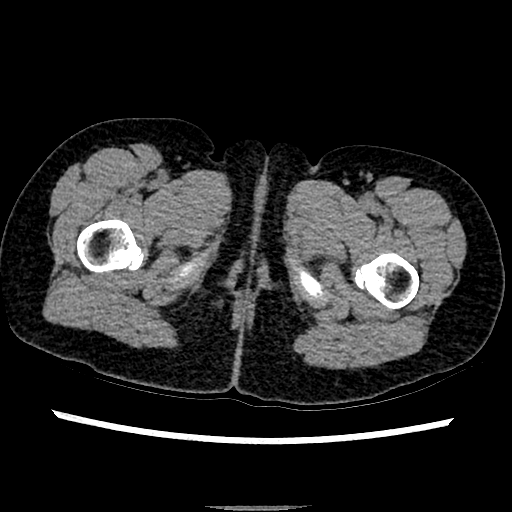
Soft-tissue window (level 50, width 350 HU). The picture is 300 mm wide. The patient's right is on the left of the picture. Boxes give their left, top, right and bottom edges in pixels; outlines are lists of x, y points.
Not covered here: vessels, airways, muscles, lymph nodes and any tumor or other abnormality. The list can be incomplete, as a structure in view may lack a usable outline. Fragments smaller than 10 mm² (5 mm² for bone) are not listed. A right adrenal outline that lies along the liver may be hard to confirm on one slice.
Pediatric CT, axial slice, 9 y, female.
On this slice:
| Structure | Location |
|---|---|
| Upper right femur | outline (109, 220) (123, 222) (131, 232) (134, 243) (142, 254) (136, 269) (119, 267) (94, 271) (88, 268) (81, 260) (77, 248) (80, 234) (92, 224) |
| Upper left femur | outline (388, 253) (396, 254) (405, 260) (415, 270) (418, 278) (415, 294) (405, 304) (396, 308) (382, 303) (368, 290) (360, 287) (355, 280) (357, 271) (364, 264) (368, 264) (379, 256) |
| Remaining bones | left=301, top=272, right=321, bottom=295 |
| Body surface (skin) | outline (119, 118) (173, 118) (189, 122) (212, 142) (215, 150) (209, 156) (212, 160) (220, 158) (226, 147) (249, 139) (264, 144) (291, 144) (316, 163) (337, 148) (369, 145) (419, 154) (447, 166) (479, 196) (499, 242) (505, 283) (501, 306) (488, 338) (470, 360) (444, 373) (371, 399) (317, 406) (263, 401) (236, 393) (204, 395) (145, 387) (107, 377) (28, 345) (13, 330) (1, 298) (1, 229) (29, 179) (60, 144) (84, 128) |